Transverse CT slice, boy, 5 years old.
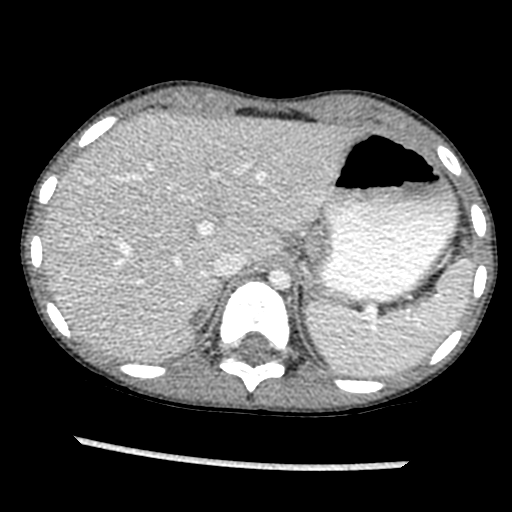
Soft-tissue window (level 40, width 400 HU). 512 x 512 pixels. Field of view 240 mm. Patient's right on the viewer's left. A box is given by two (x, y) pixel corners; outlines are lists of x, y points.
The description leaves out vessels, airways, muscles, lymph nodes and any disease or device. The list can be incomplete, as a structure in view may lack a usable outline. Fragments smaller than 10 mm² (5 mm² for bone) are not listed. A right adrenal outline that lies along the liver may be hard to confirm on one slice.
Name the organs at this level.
Liver, right adrenal, vertebral canal, left adrenal, spleen and stomach.
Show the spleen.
Outline (457, 257) (468, 258) (473, 263) (465, 305) (447, 335) (421, 360) (394, 371) (363, 376) (338, 369) (322, 357) (309, 326) (309, 312) (314, 304) (330, 302) (373, 312) (418, 298) (434, 289) (446, 265).
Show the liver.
Outline (153, 109) (206, 118) (268, 118) (340, 125) (357, 130) (339, 160) (319, 209) (303, 233) (287, 247) (229, 273) (199, 314) (190, 346) (178, 357) (164, 362) (118, 357) (85, 342) (65, 318) (52, 295) (43, 255) (48, 213) (58, 187) (72, 166) (120, 122).
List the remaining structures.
- Right adrenal: outline (222, 289) (222, 292) (212, 312) (199, 329) (217, 293)
- Vertebral canal: (238, 334)-(269, 365)
- Left adrenal: outline (304, 284) (313, 293) (328, 299) (321, 300) (307, 293) (306, 314) (303, 312) (302, 309)
- Stomach: outline (368, 132) (397, 136) (431, 157) (447, 176) (459, 209) (453, 242) (424, 282) (406, 295) (381, 301) (342, 297) (321, 286) (316, 278) (317, 235) (324, 205) (350, 146)
- Bone: (31, 236)-(42, 266); (39, 176)-(57, 203); (47, 303)-(70, 336); outline (107, 117) (113, 117) (115, 119) (111, 126) (93, 141) (81, 146) (79, 144) (79, 141) (84, 133) (94, 124); (121, 364)-(164, 378); outline (230, 358) (232, 358) (235, 361) (247, 364) (252, 368) (266, 363) (275, 362) (280, 364) (283, 367) (284, 371) (279, 377) (268, 377) (263, 379) (250, 391) (239, 376) (235, 374) (230, 374) (220, 367) (220, 364); outline (248, 282) (259, 282) (268, 286) (281, 298) (288, 326) (288, 336) (284, 348) (278, 348) (271, 344) (257, 330) (246, 332) (238, 339) (235, 346) (230, 346) (222, 340) (222, 319) (228, 300) (239, 287); (336, 380)-(382, 393); (430, 330)-(461, 363); (437, 146)-(460, 174); (471, 204)-(486, 236); (473, 265)-(486, 297)
- Body surface (skin): outline (175, 80) (206, 82) (268, 97) (290, 97) (328, 90) (368, 91) (409, 107) (449, 139) (475, 176) (489, 206) (495, 229) (497, 270) (493, 292) (477, 330) (445, 370) (418, 389) (396, 399) (332, 415) (293, 417) (270, 413) (227, 413) (191, 409) (141, 397) (90, 371) (56, 342) (34, 306) (22, 268) (22, 226) (34, 185) (65, 141) (101, 108) (135, 90)